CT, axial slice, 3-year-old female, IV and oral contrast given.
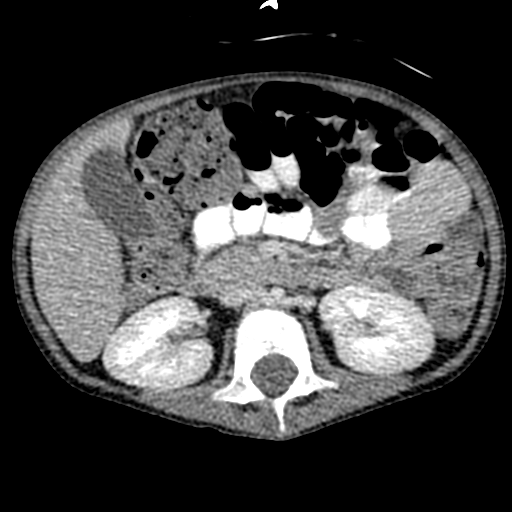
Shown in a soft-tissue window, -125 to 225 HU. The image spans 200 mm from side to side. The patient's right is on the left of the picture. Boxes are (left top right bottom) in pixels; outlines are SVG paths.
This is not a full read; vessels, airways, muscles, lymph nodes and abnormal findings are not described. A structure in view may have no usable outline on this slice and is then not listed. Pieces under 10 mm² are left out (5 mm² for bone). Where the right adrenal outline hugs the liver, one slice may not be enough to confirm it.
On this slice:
| Structure | Location |
|---|---|
| Spinal canal | outline M269 359H280L286 361L293 369V377L289 384L284 389L275 394H270L266 392L253 377V373L256 367L262 362Z |
| Liver | outline M126 118L130 120V128L124 148L112 143L95 145L84 153L76 172L81 200L115 242L122 264L121 300L115 321L97 356L81 361L61 342L40 306L33 269L34 223L42 191L61 160L92 134Z |
| Gallbladder | outline M103 146L116 148L120 152L129 176L147 203L148 225L139 235L125 237L112 232L94 216L83 198L79 184L80 167L92 150Z |
| Pancreas | outline M240 246H252L258 249H262L264 251L263 259L257 262L233 267L220 268L210 267L208 265L210 260L223 250Z |
| Duodenum | outline M255 264H281L350 272L363 276L365 281L361 284L344 286L261 283L198 295L191 294L186 288V282L190 278L217 270Z |
| Small intestine | outline M269 80L306 82L346 90L414 117L434 135L453 161L470 190L471 203L462 213L379 250L363 249L346 239L314 248L275 237L251 236L213 251H199L192 229L196 213L229 201L246 184L245 162L224 121L221 106L251 85Z |
| Large intestine | outline M191 99H204L218 105L243 160L244 179L226 196L200 204L193 210L189 229L191 265L180 283L166 293L143 296L133 291L130 284L126 244L144 238L152 231L153 213L150 200L130 163V142L138 124L146 116Z; outline M471 212L477 213L482 230L481 286L467 326L457 337L447 338L437 333L430 316L415 299L385 286L378 279L375 268L381 257L391 250L438 232Z |
| Right kidney | outline M170 296L189 298L199 309L213 351L206 374L178 388L139 387L111 376L102 358L109 338L132 314Z |
| Left kidney | outline M348 286L385 290L413 303L427 319L433 335V348L427 358L411 369L396 373L361 372L343 363L336 354L329 332L317 316V306L328 292Z |
| Bones | outline M258 310L280 311L293 318L303 333L312 372L322 380L336 384L324 385L307 394L288 398L283 404L281 419L276 409L277 400L286 393L299 371L290 357L279 352L271 351L263 355L253 363L250 370L249 378L262 397L245 403L218 401L213 398L215 391L232 380L237 330L246 315Z |
| Skin surface | outline M286 71L345 78L406 98L436 118L471 151L491 185L508 238L507 291L493 330L479 354L460 375L432 391L306 435L276 441L185 425L95 397L69 384L50 366L28 332L12 283L14 226L26 189L42 161L75 128L93 116L139 96L218 76Z |